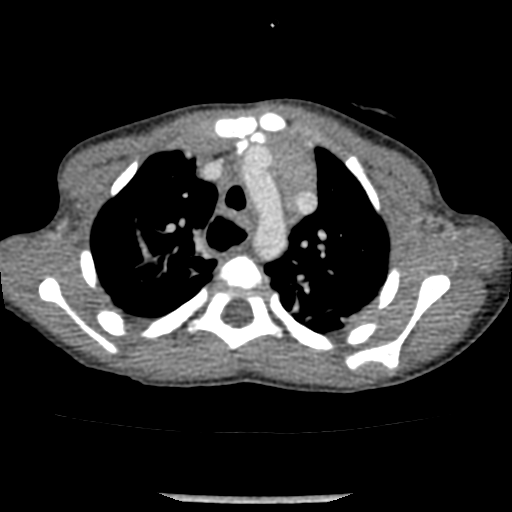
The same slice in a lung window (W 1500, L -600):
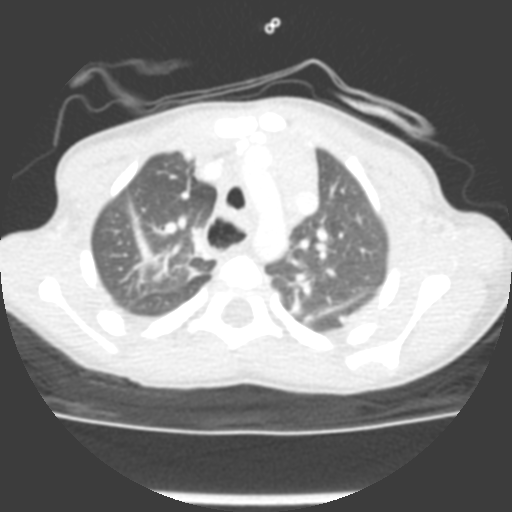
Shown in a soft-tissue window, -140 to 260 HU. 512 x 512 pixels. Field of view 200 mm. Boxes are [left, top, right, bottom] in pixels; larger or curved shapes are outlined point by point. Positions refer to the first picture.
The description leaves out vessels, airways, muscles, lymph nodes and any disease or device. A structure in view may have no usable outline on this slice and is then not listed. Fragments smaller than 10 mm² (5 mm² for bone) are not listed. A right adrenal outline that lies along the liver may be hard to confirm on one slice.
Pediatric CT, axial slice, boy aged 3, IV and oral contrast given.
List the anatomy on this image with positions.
The spinal canal is at [223, 299, 252, 328]. The right lung is at outline 174,151 180,152 186,160 192,160 195,176 212,185 217,193 205,223 190,230 193,249 189,254 190,258 212,260 215,264 209,280 186,301 161,315 137,315 118,305 103,286 92,254 92,229 102,208 131,181 151,156 with a hole 181,216 186,218 183,230 172,234 162,232 168,222 with a hole 138,231 153,253 170,250 177,244 180,246 169,260 168,273 158,280 154,278 155,268 140,264. The left lung is at outline 318,149 328,152 355,179 387,237 385,276 373,295 351,312 339,315 338,327 323,331 315,329 313,321 341,306 324,307 300,318 303,313 301,297 312,293 312,281 307,273 296,273 294,279 287,283 293,289 293,299 286,306 282,294 272,284 273,277 267,272 269,265 283,258 294,266 303,265 292,256 290,236 304,219 317,211 320,204 with a hole 320,226 328,233 328,254 324,260 318,257 315,249 315,231. The thymus is at [272, 142, 316, 190]. Esophagus at [202, 209, 253, 257]. Bones at outline 48,277 53,278 57,282 60,294 68,307 89,328 112,344 116,349 114,352 107,350 97,340 93,338 61,306 53,301 47,301 41,298 39,294 39,286; [80, 251, 95, 287]; [97, 311, 124, 335]; [111, 162, 137, 194]; outline 203,289 205,289 207,293 206,299 177,327 167,333 163,333 155,337 147,337 142,334 154,322 170,314 188,302; outline 217,293 228,293 230,295 219,315 224,324 232,328 242,328 249,325 253,321 254,315 248,298 258,296 263,301 269,319 280,330 281,334 279,336 276,334 260,335 235,348 231,348 212,331 205,329 189,330 189,328 194,325 193,322 205,314 212,298; [215, 117, 257, 137]; [220, 256, 261, 288]; [260, 113, 285, 131]; outline 274,294 276,294 277,299 282,308 296,322 309,330 323,336 331,344 331,347 328,349 316,349 300,342 293,336 285,323 273,311 270,306 270,298; outline 352,156 357,160 365,177 373,188 378,199 378,208 376,208 373,204 361,181 346,164 346,161; outline 434,275 446,276 450,283 449,287 420,315 404,338 399,349 397,365 390,368 380,361 370,360 365,361 353,369 349,367 346,363 348,357 367,349 385,345 398,338 414,313 423,281; [348, 323, 375, 344]; [379, 270, 399, 308]. Skin surface at outline 276,98 322,104 355,116 389,134 426,163 441,191 453,205 489,220 510,234 511,272 507,298 510,302 457,356 414,379 358,392 303,392 254,384 162,387 79,363 1,303 1,237 31,230 51,215 57,199 60,166 76,145 117,126 184,106.